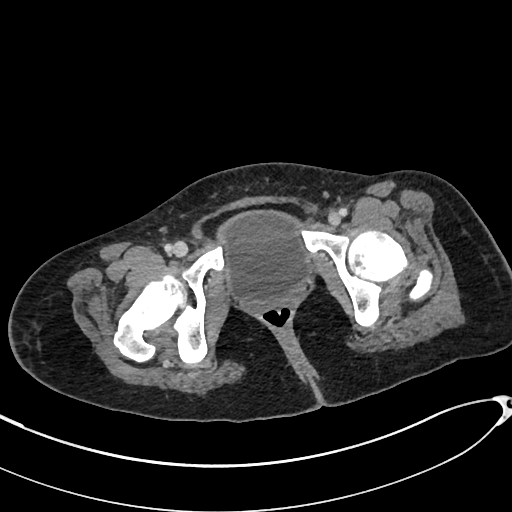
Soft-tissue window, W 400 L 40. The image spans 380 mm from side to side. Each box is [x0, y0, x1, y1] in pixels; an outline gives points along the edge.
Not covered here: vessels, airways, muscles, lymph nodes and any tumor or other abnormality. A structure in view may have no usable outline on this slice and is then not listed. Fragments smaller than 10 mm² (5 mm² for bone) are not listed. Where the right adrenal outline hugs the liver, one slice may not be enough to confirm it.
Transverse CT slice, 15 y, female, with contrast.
Structures:
Right proximal femur at outline 167,274 177,277 185,285 188,294 185,306 183,309 178,307 168,319 157,327 143,330 143,340 155,349 149,359 137,361 123,354 113,342 114,334 118,330 119,319 131,307 149,282 160,281. The urinary bladder is at outline 252,210 275,210 294,216 312,261 311,273 303,283 286,296 266,303 245,302 230,293 225,280 225,252 216,239 216,233 225,221. The rectum is at [259, 305, 293, 342]. The left proximal femur is at [348, 230, 407, 281]; outline 422,269 429,270 432,273 433,275 431,284 427,292 413,300 410,298 409,293 416,285 419,273. Other bones: outline 218,247 221,249 223,266 220,269 208,269 201,283 205,298 203,332 207,351 199,361 187,363 179,354 178,332 174,325 188,306 192,308 196,307 197,301 192,288 183,274 201,256; outline 305,230 326,232 347,238 347,262 349,268 356,276 372,281 380,289 377,300 377,318 373,323 361,325 357,322 352,299 338,273 335,262 324,249 311,251 307,248 302,236 302,232. Skin surface at outline 270,162 367,175 414,170 432,174 452,185 477,213 510,263 511,346 488,355 454,361 352,403 322,407 291,417 262,418 244,423 166,421 104,409 51,389 20,365 8,335 10,313 21,288 42,264 72,246 139,218 201,178 231,168.